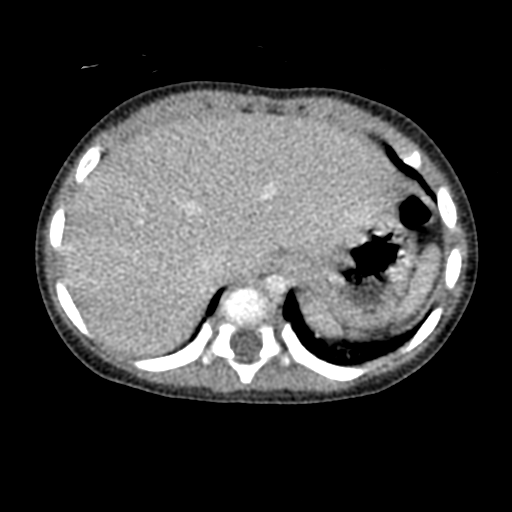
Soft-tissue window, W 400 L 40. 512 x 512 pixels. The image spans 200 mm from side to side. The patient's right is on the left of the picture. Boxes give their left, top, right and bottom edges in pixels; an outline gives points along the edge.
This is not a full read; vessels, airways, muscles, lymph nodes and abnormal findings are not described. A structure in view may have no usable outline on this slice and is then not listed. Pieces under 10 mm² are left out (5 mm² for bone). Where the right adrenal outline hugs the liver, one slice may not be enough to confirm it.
CT, axial slice, girl under 2 years old, with intravenous and oral contrast.
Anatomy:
[{"structure": "liver", "location": ["outline (214, 114) (286, 116) (330, 125) (360, 139) (402, 186) (402, 190) (322, 253) (312, 255) (282, 248) (260, 265) (225, 271) (211, 289) (191, 331) (172, 349) (147, 356) (122, 353) (92, 334) (66, 282) (65, 251) (74, 202) (95, 169) (119, 147) (170, 122)"]},
{"structure": "vertebral canal", "location": ["left=232, top=328, right=261, bottom=356"]},
{"structure": "esophagus", "location": ["left=273, top=253, right=300, bottom=271"]},
{"structure": "left lung", "location": ["outline (289, 294) (292, 294) (294, 296) (301, 317) (307, 328) (315, 338) (323, 341) (335, 350) (335, 353) (333, 355) (318, 355) (308, 349) (300, 340) (292, 324) (284, 317) (283, 314) (284, 303)", "left=351, top=345, right=377, bottom=359", "outline (389, 148) (392, 150) (396, 157) (415, 174) (415, 177) (408, 175) (392, 161) (387, 152)"]},
{"structure": "stomach", "location": ["outline (380, 215) (391, 218) (413, 236) (416, 245) (413, 267) (385, 326) (376, 329) (351, 327) (341, 322) (308, 288) (302, 279) (301, 267) (305, 261) (331, 251)"]},
{"structure": "spleen", "location": ["outline (307, 293) (315, 297) (341, 326) (347, 329) (363, 332) (367, 335) (361, 339) (353, 339) (347, 337) (329, 337) (320, 332) (311, 322) (306, 309) (304, 296)", "outline (431, 243) (435, 243) (440, 250) (439, 268) (433, 286) (418, 309) (408, 318) (396, 324) (393, 321) (396, 309) (406, 296) (422, 251)"]},
{"structure": "large bowel", "location": ["left=395, top=193, right=433, bottom=231"]},
{"structure": "bone", "location": ["left=50, top=209, right=64, bottom=247", "left=57, top=283, right=87, bottom=333", "left=76, top=147, right=99, bottom=182", "outline (206, 323) (210, 327) (211, 334) (203, 346) (200, 354) (192, 361) (175, 368) (160, 371) (150, 371) (138, 367) (136, 365) (136, 362) (142, 360) (168, 356) (182, 350) (196, 339)", "outline (223, 324) (230, 324) (234, 327) (234, 330) (229, 337) (229, 347) (234, 354) (232, 360) (241, 365) (251, 365) (261, 359) (259, 354) (263, 346) (263, 339) (260, 329) (262, 327) (271, 328) (273, 338) (279, 350) (276, 354) (270, 356) (257, 369) (249, 382) (245, 383) (240, 379) (238, 372) (230, 364) (226, 357) (217, 355) (212, 351) (212, 346) (220, 332) (219, 328)", "left=225, top=289, right=263, bottom=323", "outline (287, 324) (289, 325) (290, 329) (299, 343) (309, 353) (319, 360) (335, 366) (360, 369) (364, 371) (356, 377) (348, 380) (336, 380) (330, 379) (296, 361) (282, 336) (282, 331)", "left=404, top=151, right=420, bottom=167", "outline (439, 308) (441, 311) (439, 318) (433, 329) (417, 345) (409, 350) (405, 350) (432, 312)", "left=438, top=188, right=456, bottom=228", "left=445, top=249, right=461, bottom=287"]},
{"structure": "body surface (skin)", "location": ["outline (195, 80) (275, 87) (326, 87) (352, 92) (402, 113) (441, 150) (457, 175) (471, 208) (477, 235) (478, 264) (473, 290) (463, 314) (446, 341) (420, 368) (385, 389) (348, 399) (303, 404) (220, 403) (167, 397) (116, 383) (92, 371) (67, 347) (48, 315) (36, 275) (35, 237) (46, 194) (74, 146) (109, 111) (151, 88)"]}]